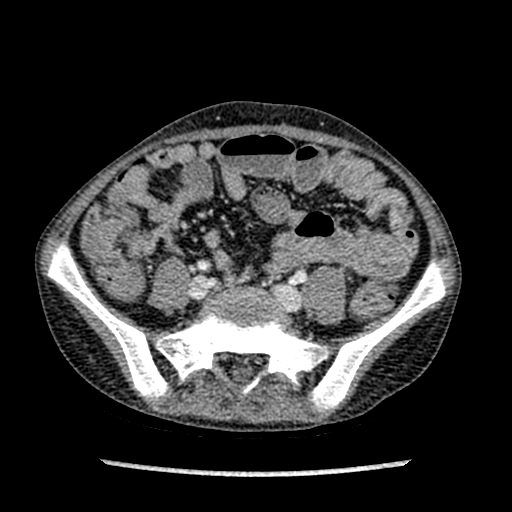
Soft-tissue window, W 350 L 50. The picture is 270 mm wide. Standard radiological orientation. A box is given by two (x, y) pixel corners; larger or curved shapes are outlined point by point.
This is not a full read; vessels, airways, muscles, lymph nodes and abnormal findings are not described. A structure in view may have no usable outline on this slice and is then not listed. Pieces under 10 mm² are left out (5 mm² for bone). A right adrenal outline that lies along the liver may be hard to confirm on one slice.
Axial CT image, 12-year-old male, with intravenous contrast.
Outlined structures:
- Small bowel: outline (261, 132) (276, 132) (297, 146) (318, 144) (326, 148) (329, 155) (342, 148) (367, 158) (385, 175) (386, 186) (407, 196) (413, 211) (410, 226) (418, 236) (419, 246) (403, 278) (395, 280) (372, 272) (358, 272) (340, 263) (312, 263) (281, 273) (264, 273) (262, 266) (271, 259) (272, 237) (291, 228) (286, 224) (270, 223) (255, 210) (250, 196) (262, 184) (283, 193) (292, 209) (322, 209) (348, 231) (364, 226) (388, 233) (390, 211) (385, 207) (372, 220) (364, 213) (365, 199) (351, 199) (327, 181) (321, 180) (310, 189) (299, 191) (289, 176) (267, 177) (246, 172) (243, 174) (246, 193) (236, 200) (227, 192) (220, 165) (214, 156) (207, 158) (212, 168) (212, 195) (185, 206) (177, 228) (172, 230) (183, 255) (167, 251) (160, 238) (154, 252) (143, 257) (126, 254) (108, 262) (92, 263) (84, 256) (80, 231) (86, 214) (95, 202) (102, 206) (106, 203) (113, 182) (133, 159) (164, 146) (183, 143) (190, 144) (197, 152) (202, 140) (218, 147) (229, 138); outline (213, 229) (216, 229) (218, 231) (218, 246) (231, 258) (234, 263) (234, 274) (237, 276) (246, 266) (251, 265) (254, 269) (254, 276) (251, 279) (230, 287) (227, 287) (225, 285) (223, 274) (221, 271) (218, 270) (214, 257) (203, 239) (204, 235)
- Large bowel: (92, 258)-(145, 302); (350, 274)-(397, 322)
- Bone: outline (60, 246) (68, 250) (78, 273) (98, 302) (114, 317) (145, 336) (151, 359) (166, 383) (162, 394) (157, 396) (153, 391) (144, 395) (135, 386) (123, 348) (114, 333) (82, 301) (48, 275) (53, 255); outline (210, 316) (214, 316) (219, 323) (228, 322) (243, 329) (263, 327) (273, 322) (285, 334) (324, 347) (327, 355) (311, 368) (296, 372) (296, 382) (283, 372) (268, 371) (270, 355) (267, 353) (227, 350) (213, 353) (211, 367) (194, 369) (182, 378) (172, 362) (156, 347) (156, 343) (160, 338) (200, 324); (244, 379)-(258, 392); outline (432, 263) (439, 269) (444, 294) (399, 324) (369, 350) (355, 371) (345, 395) (335, 405) (317, 405) (313, 398) (314, 389) (332, 366) (340, 349) (348, 342) (373, 332) (389, 321) (412, 296)
- Body surface (skin): outline (229, 101) (307, 106) (348, 122) (384, 147) (416, 177) (436, 202) (451, 231) (460, 261) (461, 283) (441, 346) (428, 367) (413, 382) (355, 419) (309, 430) (276, 433) (227, 433) (155, 419) (117, 403) (84, 380) (58, 348) (46, 322) (36, 281) (35, 251) (42, 232) (57, 211) (92, 176) (153, 132) (190, 112)